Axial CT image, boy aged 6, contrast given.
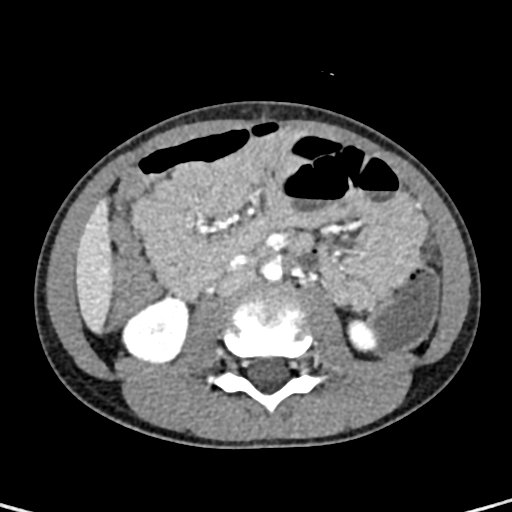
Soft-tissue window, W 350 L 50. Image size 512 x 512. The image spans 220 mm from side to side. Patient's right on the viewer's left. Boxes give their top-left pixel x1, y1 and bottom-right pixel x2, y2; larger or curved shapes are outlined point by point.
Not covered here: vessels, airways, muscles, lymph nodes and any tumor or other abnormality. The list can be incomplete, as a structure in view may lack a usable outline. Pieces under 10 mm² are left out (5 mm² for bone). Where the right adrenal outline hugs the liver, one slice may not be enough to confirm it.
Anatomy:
[{"structure": "liver", "location": ["outline [106, 195, 112, 285, 105, 319, 100, 330, 95, 331, 86, 322, 78, 300, 77, 254, 85, 226, 96, 206]"]},
{"structure": "large bowel", "location": ["outline [261, 121, 274, 121, 281, 127, 273, 134, 252, 137, 244, 147, 221, 161, 180, 165, 151, 180, 143, 193, 129, 203, 126, 210, 128, 224, 141, 245, 151, 277, 163, 291, 115, 329, 105, 330, 117, 250, 110, 232, 110, 220, 122, 172, 157, 148]", "outline [417, 264, 430, 268, 438, 279, 438, 300, 431, 328, 419, 343, 409, 349, 393, 355, 377, 354, 374, 351, 378, 346, 378, 339, 368, 318, 384, 294]"]},
{"structure": "right kidney", "location": ["outline [171, 298, 182, 301, 187, 308, 186, 330, 179, 351, 172, 359, 165, 362, 151, 362, 135, 356, 128, 350, 123, 341, 122, 336, 126, 324, 146, 307]"]},
{"structure": "small bowel", "location": ["outline [288, 128, 355, 144, 382, 158, 394, 169, 402, 189, 427, 222, 427, 239, 418, 249, 417, 261, 380, 295, 369, 311, 357, 311, 348, 305, 337, 304, 319, 273, 287, 264, 284, 260, 288, 250, 286, 238, 281, 232, 273, 231, 263, 239, 270, 250, 267, 255, 259, 256, 253, 249, 236, 255, 230, 259, 222, 276, 208, 283, 193, 297, 185, 299, 176, 295, 157, 276, 150, 263, 144, 241, 132, 224, 133, 206, 156, 182, 170, 176, 176, 169, 191, 164, 217, 164, 241, 152, 254, 139, 266, 138]"]},
{"structure": "left kidney", "location": ["x1=347 y1=319 x2=376 y2=351"]},
{"structure": "bone", "location": ["outline [227, 373, 244, 378, 261, 394, 268, 396, 280, 390, 292, 379, 299, 378, 303, 375, 319, 378, 320, 380, 307, 392, 294, 392, 286, 396, 271, 411, 264, 404, 252, 397, 247, 392, 242, 390, 228, 392, 212, 380, 209, 380, 210, 378, 215, 380]", "outline [250, 303, 254, 305, 257, 303, 262, 306, 260, 312, 263, 317, 260, 321, 263, 326, 271, 322, 274, 323, 278, 319, 279, 313, 284, 316, 286, 309, 297, 310, 298, 317, 293, 323, 298, 330, 293, 340, 295, 342, 301, 341, 306, 336, 310, 336, 311, 342, 305, 351, 296, 357, 284, 355, 242, 357, 231, 351, 226, 345, 224, 337, 228, 331, 237, 337, 239, 336, 241, 330, 234, 323, 233, 317, 241, 306]"]},
{"structure": "body surface (skin)", "location": ["outline [238, 101, 306, 104, 347, 116, 379, 132, 430, 171, 453, 201, 469, 233, 477, 260, 481, 295, 475, 336, 463, 363, 452, 379, 426, 403, 367, 435, 328, 445, 259, 449, 207, 448, 159, 439, 116, 423, 84, 404, 62, 383, 43, 350, 34, 309, 36, 267, 48, 228, 70, 190, 103, 156, 147, 128, 190, 110]"]}]